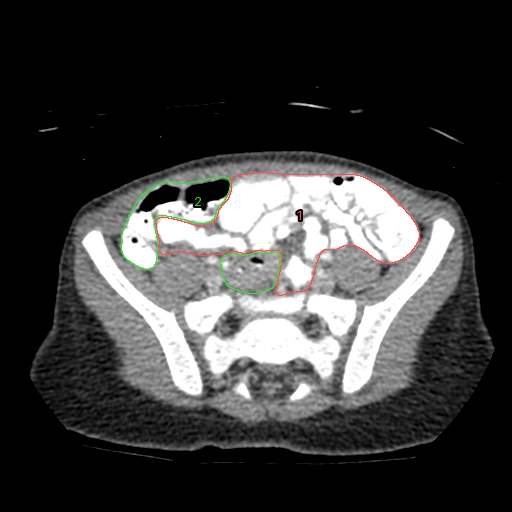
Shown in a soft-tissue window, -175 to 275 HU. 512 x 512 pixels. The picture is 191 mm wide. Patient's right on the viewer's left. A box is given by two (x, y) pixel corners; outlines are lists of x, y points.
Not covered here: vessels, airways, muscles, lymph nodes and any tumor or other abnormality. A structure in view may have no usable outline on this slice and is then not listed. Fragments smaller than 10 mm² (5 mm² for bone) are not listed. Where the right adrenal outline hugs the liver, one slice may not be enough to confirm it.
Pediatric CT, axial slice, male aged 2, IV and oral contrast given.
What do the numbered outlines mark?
1: small bowel
2: large bowel
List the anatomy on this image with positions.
- Small bowel: outline (257, 172) (363, 176) (386, 190) (411, 216) (419, 231) (418, 241) (409, 254) (392, 263) (378, 261) (354, 245) (325, 249) (319, 255) (309, 287) (282, 295) (274, 291) (281, 264) (278, 250) (228, 251) (208, 255) (182, 251) (160, 253) (157, 218) (168, 217) (198, 226) (208, 224) (216, 219) (218, 209) (229, 196) (231, 177)
- Large bowel: outline (220, 176) (229, 179) (230, 187) (211, 221) (195, 223) (159, 215) (154, 220) (157, 237) (157, 258) (154, 266) (141, 269) (123, 256) (122, 230) (134, 204) (144, 192) (165, 181) (187, 183); (220, 251)-(280, 293)
- Bone: outline (93, 230) (101, 233) (108, 253) (129, 282) (158, 307) (173, 312) (199, 371) (201, 381) (199, 393) (188, 393) (175, 384) (163, 348) (150, 325) (111, 286) (96, 266) (82, 243) (87, 234); (184, 294)-(232, 334); outline (259, 318) (289, 320) (313, 342) (331, 336) (337, 341) (339, 351) (331, 363) (330, 374) (322, 377) (309, 360) (299, 356) (284, 363) (260, 362) (249, 356) (241, 356) (233, 359) (220, 373) (214, 373) (204, 355) (207, 338) (214, 335) (221, 340) (232, 340) (249, 322); (237, 384)-(249, 397); (239, 293)-(304, 314); (290, 383)-(310, 400); (306, 293)-(356, 336); outline (439, 218) (444, 219) (453, 228) (453, 234) (439, 263) (389, 324) (379, 344) (369, 378) (358, 389) (352, 392) (344, 391) (345, 366) (364, 308) (383, 301) (409, 276) (424, 254) (431, 238) (433, 224)
- Body surface (skin): outline (273, 149) (313, 150) (350, 158) (441, 192) (460, 207) (473, 239) (481, 302) (490, 335) (487, 362) (464, 403) (429, 440) (408, 449) (366, 456) (310, 456) (263, 449) (158, 451) (99, 441) (70, 428) (40, 392) (34, 379) (33, 361) (50, 320) (60, 252) (76, 213) (89, 201) (114, 188) (188, 160) (229, 152)